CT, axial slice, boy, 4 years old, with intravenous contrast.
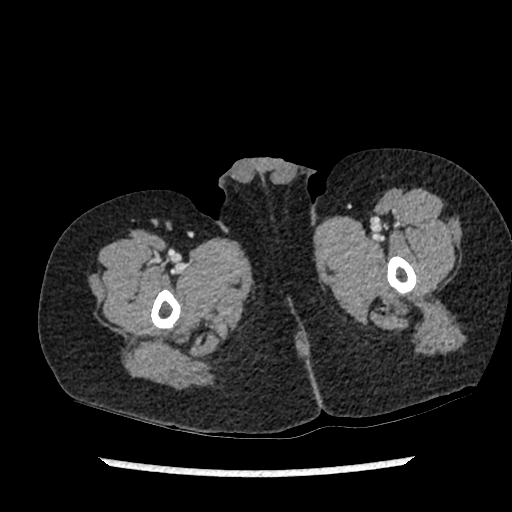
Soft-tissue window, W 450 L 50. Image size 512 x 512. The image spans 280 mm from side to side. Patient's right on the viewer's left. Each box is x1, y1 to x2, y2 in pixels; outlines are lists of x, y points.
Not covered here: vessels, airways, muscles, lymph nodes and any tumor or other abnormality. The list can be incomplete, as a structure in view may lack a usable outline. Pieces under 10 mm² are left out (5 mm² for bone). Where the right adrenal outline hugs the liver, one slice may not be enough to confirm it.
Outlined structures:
- Gonads: x1=232 y1=160 x2=254 y2=182; x1=270 y1=163 x2=297 y2=184; area 2.5 cm²
- Bone: x1=151 y1=289 x2=180 y2=328; x1=387 y1=256 x2=416 y2=293
- Body surface (skin): outline [380, 148, 418, 150, 455, 163, 484, 188, 510, 226, 510, 298, 487, 363, 471, 385, 386, 415, 320, 417, 271, 434, 198, 434, 154, 425, 80, 403, 60, 386, 40, 343, 40, 292, 54, 246, 82, 214, 113, 198, 154, 189, 176, 192, 202, 210, 212, 212, 221, 201, 224, 174, 241, 160, 254, 157, 285, 160, 304, 168, 312, 183, 319, 186, 344, 158]